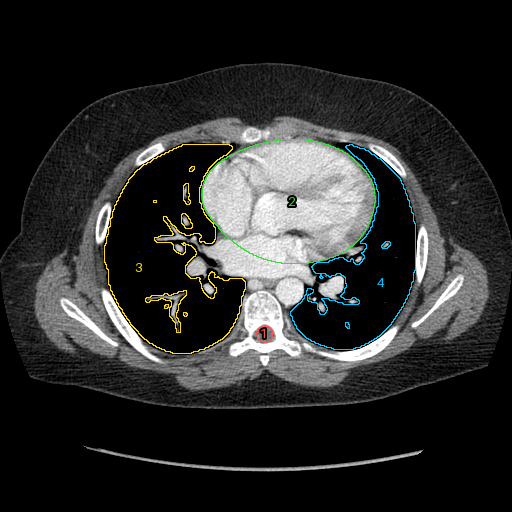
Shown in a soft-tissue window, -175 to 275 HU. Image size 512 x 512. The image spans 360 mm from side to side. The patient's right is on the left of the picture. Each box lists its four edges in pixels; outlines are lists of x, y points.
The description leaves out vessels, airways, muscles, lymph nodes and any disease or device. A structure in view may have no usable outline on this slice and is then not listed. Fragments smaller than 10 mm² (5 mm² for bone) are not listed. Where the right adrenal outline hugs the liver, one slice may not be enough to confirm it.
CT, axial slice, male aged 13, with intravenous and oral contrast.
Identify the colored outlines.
1: spinal canal
2: heart
3: right lung
4: left lung
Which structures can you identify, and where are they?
Right lung: outline (182, 144) (232, 146) (208, 169) (199, 188) (199, 201) (215, 227) (215, 239) (212, 243) (200, 242) (198, 233) (185, 235) (179, 232) (165, 216) (163, 219) (173, 234) (154, 239) (171, 242) (181, 254) (185, 251) (183, 242) (195, 249) (196, 254) (185, 266) (185, 272) (191, 278) (200, 278) (201, 287) (209, 297) (212, 298) (216, 291) (208, 279) (211, 271) (215, 277) (224, 280) (242, 278) (245, 289) (237, 318) (222, 339) (191, 353) (172, 353) (144, 339) (118, 306) (108, 284) (104, 245) (114, 205) (128, 179) (143, 164) with a hole (186, 183) (190, 201) (188, 204) (183, 199) (183, 186) with a hole (183, 213) (192, 224) (190, 228) (181, 222) with a hole (184, 290) (186, 294) (176, 312) (180, 323) (180, 331) (177, 332) (169, 315) (171, 301) (160, 298) (147, 302) (145, 299); 89.4 cm²
Heart: outline (281, 139) (313, 140) (338, 148) (351, 156) (371, 179) (375, 202) (370, 221) (360, 238) (338, 255) (308, 263) (263, 259) (229, 239) (204, 208) (203, 183) (218, 162) (249, 146); 83.8 cm²
Spinal canal: outline (264, 325) (268, 326) (272, 330) (272, 337) (267, 342) (259, 340) (256, 335) (258, 328)
Esophagus: left=261, top=279, right=276, bottom=287
Left lung: outline (349, 144) (374, 154) (400, 178) (415, 223) (415, 270) (403, 306) (379, 336) (353, 349) (333, 349) (306, 338) (296, 328) (290, 311) (302, 300) (307, 288) (313, 289) (307, 299) (317, 303) (321, 314) (327, 309) (321, 298) (344, 304) (359, 302) (354, 297) (344, 299) (340, 296) (346, 286) (342, 275) (337, 273) (329, 277) (322, 273) (320, 278) (320, 274) (311, 267) (316, 262) (338, 257) (348, 261) (352, 258) (358, 264) (364, 257) (361, 252) (366, 245) (360, 241) (372, 225) (378, 192) (364, 164) (345, 147); 57.1 cm²
Bones: outline (62, 299) (66, 299) (74, 304) (106, 336) (115, 342) (117, 345) (112, 345) (100, 337) (85, 324) (70, 316) (62, 306); outline (107, 204) (109, 206) (109, 218) (107, 222) (107, 228) (101, 242) (97, 243) (96, 223) (101, 209); outline (103, 291) (106, 291) (111, 296) (115, 305) (137, 335) (141, 344) (147, 352) (155, 357) (158, 361) (151, 359) (136, 349) (120, 332) (112, 321) (105, 307) (102, 296); outline (159, 143) (163, 148) (161, 151) (142, 163) (136, 163) (137, 158) (141, 153); outline (259, 291) (269, 293) (279, 304) (283, 322) (281, 331) (288, 340) (299, 345) (299, 353) (297, 355) (293, 356) (280, 348) (270, 352) (259, 352) (249, 348) (237, 355) (231, 354) (231, 346) (242, 342) (249, 335) (244, 324) (244, 304) (252, 294) (256, 294) with a hole (262, 324) (267, 324) (273, 329) (275, 339) (272, 342) (259, 343) (252, 339) (251, 335) (253, 331); outline (253, 128) (260, 130) (261, 136) (254, 141) (246, 141) (242, 137) (243, 133) (248, 129); left=260, top=356, right=268, bottom=365; left=304, top=343, right=311, bottom=349; outline (394, 327) (396, 331) (389, 343) (383, 349) (372, 356) (360, 360) (346, 361) (330, 357) (327, 355) (323, 355) (320, 353) (325, 352) (330, 354) (337, 354) (357, 350) (375, 341); outline (371, 145) (378, 146) (389, 152) (398, 161) (403, 168) (405, 174) (401, 175) (396, 171) (370, 148); outline (458, 276) (461, 276) (463, 278) (461, 281) (461, 285) (457, 291) (443, 301) (423, 321) (416, 326) (412, 326) (414, 322) (423, 317) (432, 308) (447, 287); outline (422, 227) (424, 228) (427, 234) (428, 249) (425, 269) (421, 280) (418, 281) (416, 255) (418, 235)
Skin surface: outline (264, 62) (309, 66) (404, 88) (434, 106) (473, 151) (497, 192) (510, 226) (511, 239) (510, 294) (486, 362) (477, 369) (371, 401) (253, 409) (156, 405) (34, 377) (20, 354) (2, 298) (0, 256) (18, 232) (28, 187) (53, 142) (80, 111) (110, 94) (172, 82) (217, 68)